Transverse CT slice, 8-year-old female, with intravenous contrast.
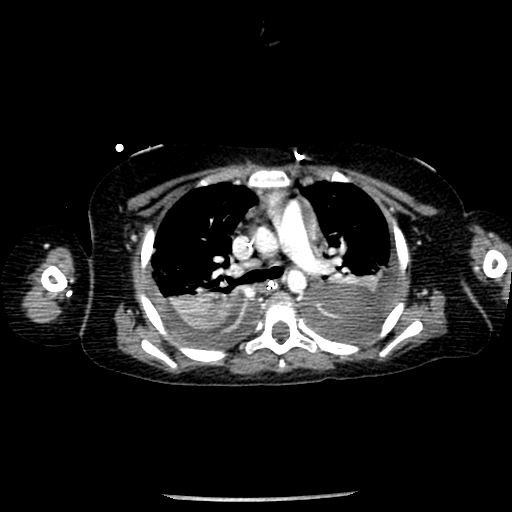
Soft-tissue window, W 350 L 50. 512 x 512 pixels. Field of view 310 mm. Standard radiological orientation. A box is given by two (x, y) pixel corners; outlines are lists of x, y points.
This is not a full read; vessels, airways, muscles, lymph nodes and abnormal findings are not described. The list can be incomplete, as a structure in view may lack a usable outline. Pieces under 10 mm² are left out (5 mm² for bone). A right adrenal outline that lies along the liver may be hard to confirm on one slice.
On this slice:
| Organ or tissue | Where |
|---|---|
| Right lung | outline (222, 182) (245, 187) (254, 195) (254, 203) (229, 234) (229, 251) (211, 258) (217, 266) (208, 278) (197, 284) (188, 284) (187, 289) (193, 286) (182, 293) (164, 294) (152, 264) (159, 252) (156, 236) (163, 220) (173, 206) (192, 190) |
| Esophagus | (260, 280)-(278, 292) |
| Spinal canal | outline (278, 321) (283, 321) (288, 326) (290, 330) (290, 334) (288, 337) (275, 338) (271, 335) (271, 329) (273, 325) |
| Left lung | outline (323, 181) (352, 184) (375, 203) (385, 220) (388, 232) (389, 256) (385, 263) (360, 273) (345, 264) (347, 243) (341, 239) (336, 246) (330, 244) (322, 231) (314, 207) (303, 193) (305, 188) |
| Skeleton | outline (50, 266) (55, 266) (64, 275) (67, 282) (66, 286) (62, 290) (51, 292) (43, 286) (41, 282) (41, 275); outline (150, 230) (153, 232) (152, 251) (145, 265) (142, 266) (141, 250) (145, 237); outline (142, 296) (148, 299) (155, 308) (165, 333) (161, 333) (150, 321) (142, 304); outline (143, 340) (148, 341) (157, 348) (172, 361) (175, 364) (175, 366) (172, 367) (161, 358) (148, 353) (141, 346); outline (182, 348) (217, 351) (221, 352) (223, 356) (213, 361) (200, 361) (192, 359) (187, 356) (182, 351); outline (280, 302) (288, 302) (290, 304) (289, 307) (293, 310) (296, 320) (296, 328) (304, 337) (311, 341) (314, 340) (298, 326) (300, 320) (322, 338) (332, 342) (351, 345) (357, 349) (348, 354) (335, 354) (322, 349) (316, 344) (314, 351) (310, 351) (304, 347) (293, 346) (279, 354) (268, 347) (251, 349) (249, 353) (246, 350) (247, 344) (263, 333) (268, 310) (273, 305) with a hole (280, 319) (289, 326) (290, 333) (290, 336) (281, 345) (271, 336) (272, 325); outline (259, 171) (280, 171) (285, 175) (289, 182) (283, 186) (261, 187) (250, 185) (249, 182) (251, 176); (332, 172)-(347, 181); outline (415, 321) (421, 323) (422, 328) (420, 331) (414, 335) (405, 337) (384, 355) (380, 355) (380, 353) (383, 350); outline (399, 304) (401, 304) (403, 307) (402, 312) (399, 315) (393, 327) (384, 335) (382, 335) (381, 334) (383, 325) (387, 317) (393, 309); outline (394, 227) (397, 228) (403, 236) (407, 250) (408, 260) (404, 268) (402, 267) (396, 248); outline (490, 250) (498, 251) (506, 260) (506, 268) (501, 275) (497, 277) (488, 276) (483, 269) (483, 262) (485, 256) |
| Outer skin contour | outline (187, 142) (288, 147) (358, 142) (382, 146) (426, 163) (468, 207) (495, 214) (510, 224) (510, 299) (497, 331) (472, 355) (441, 359) (398, 373) (293, 385) (240, 387) (173, 385) (140, 379) (102, 367) (76, 345) (41, 345) (17, 333) (1, 298) (1, 266) (17, 243) (30, 232) (48, 225) (63, 226) (84, 236) (88, 230) (90, 198) (99, 182) (114, 167) (145, 148) |